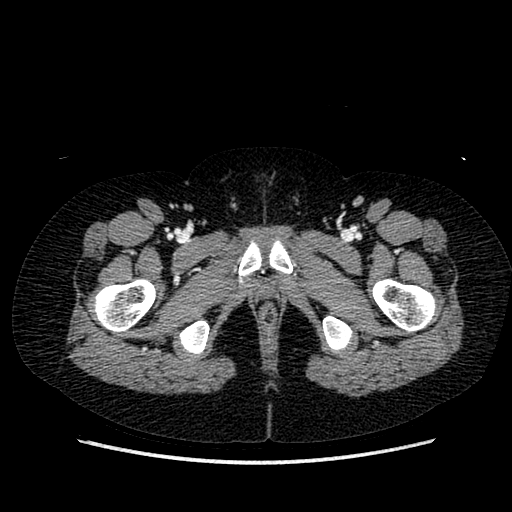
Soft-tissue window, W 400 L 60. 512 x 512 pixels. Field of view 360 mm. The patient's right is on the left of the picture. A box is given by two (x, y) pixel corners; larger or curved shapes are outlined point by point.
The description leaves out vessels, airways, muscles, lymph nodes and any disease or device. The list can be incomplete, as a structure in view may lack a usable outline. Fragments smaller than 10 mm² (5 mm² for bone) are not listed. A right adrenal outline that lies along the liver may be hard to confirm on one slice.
Axial CT, boy, 13 years old, with intravenous and oral contrast.
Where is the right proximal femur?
At (94, 279)-(155, 330).
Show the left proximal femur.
At (372, 280)-(434, 330).
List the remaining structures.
- Rectum: (259, 302)-(276, 325)
- Other bones: (180, 320)-(209, 353); (238, 243)-(261, 275); (270, 241)-(292, 273); (322, 316)-(351, 349)
- Outer skin contour: outline (256, 146) (307, 150) (347, 174) (381, 171) (426, 178) (454, 191) (483, 217) (510, 258) (510, 295) (487, 363) (467, 390) (407, 423) (360, 437) (323, 443) (266, 441) (215, 445) (166, 439) (117, 425) (79, 406) (29, 369) (12, 329) (14, 290) (30, 247) (66, 202) (89, 186) (110, 178) (154, 171) (185, 174) (218, 152)